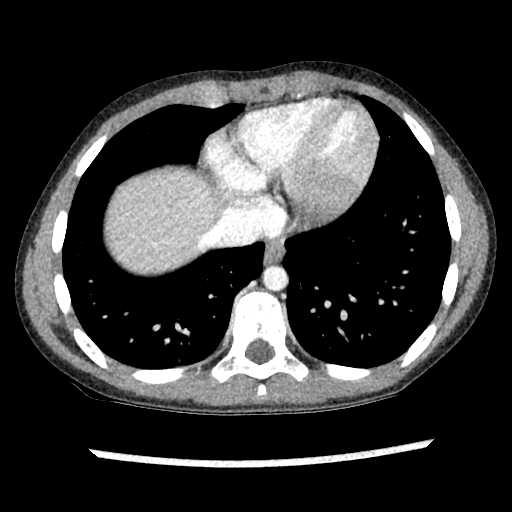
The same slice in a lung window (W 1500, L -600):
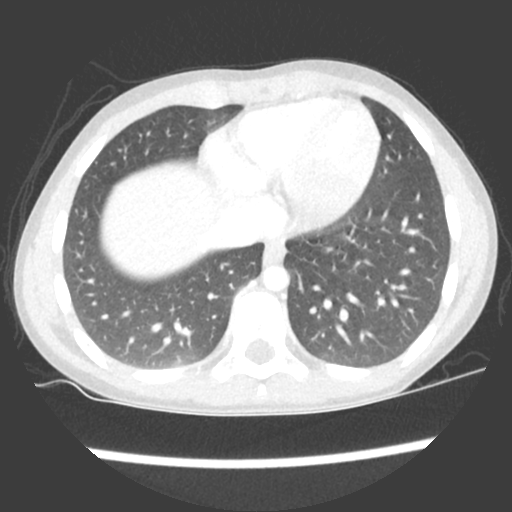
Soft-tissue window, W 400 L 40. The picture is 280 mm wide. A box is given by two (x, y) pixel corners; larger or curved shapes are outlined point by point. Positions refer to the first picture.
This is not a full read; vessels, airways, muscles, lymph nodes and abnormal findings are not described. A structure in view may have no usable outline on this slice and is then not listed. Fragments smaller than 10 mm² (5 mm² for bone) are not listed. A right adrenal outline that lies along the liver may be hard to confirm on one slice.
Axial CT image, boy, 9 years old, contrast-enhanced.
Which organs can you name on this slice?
Right lung, liver, heart, spinal canal, esophagus and left lung.
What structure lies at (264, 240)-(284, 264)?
Esophagus.
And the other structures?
Right lung: outline (227, 104) (238, 104) (242, 108) (205, 136) (194, 159) (151, 165) (113, 186) (101, 213) (101, 248) (110, 262) (124, 274) (138, 280) (154, 280) (187, 268) (208, 253) (258, 242) (263, 245) (261, 270) (235, 292) (227, 326) (213, 350) (203, 358) (190, 362) (178, 355) (170, 363) (152, 363) (150, 367) (121, 361) (109, 355) (87, 333) (76, 314) (64, 276) (64, 241) (78, 185) (101, 150) (136, 120) (167, 106) (214, 110) with a hole (176, 319) (192, 332) (189, 345) (187, 338) (173, 329) with a hole (157, 322) (162, 324) (162, 328) (152, 332) (151, 326)
Liver: outline (161, 167) (185, 167) (204, 175) (219, 193) (221, 206) (215, 223) (197, 241) (196, 252) (191, 259) (167, 272) (140, 273) (124, 266) (110, 253) (104, 236) (105, 217) (121, 183)
Heart: outline (318, 97) (344, 98) (363, 107) (378, 135) (373, 165) (357, 197) (336, 218) (317, 227) (270, 237) (247, 209) (223, 206) (219, 189) (200, 166) (200, 153) (210, 134) (253, 110)
Spinal canal: (245, 339)-(275, 364)
Left lung: outline (363, 96) (386, 106) (397, 116) (429, 157) (443, 197) (449, 258) (437, 310) (421, 332) (396, 357) (376, 365) (355, 367) (317, 357) (298, 340) (288, 318) (290, 274) (284, 266) (284, 257) (288, 251) (288, 240) (333, 224) (358, 201) (370, 181) (381, 138) (372, 114) (361, 101) with a hole (405, 217) (408, 219) (406, 228) (417, 229) (417, 234) (412, 236) (401, 230) (401, 221) with a hole (393, 283) (402, 283) (406, 288) (392, 290) (390, 286) with a hole (348, 291) (358, 299) (358, 304) (353, 304) (345, 296) with a hole (326, 297) (332, 302) (328, 310) (323, 306) with a hole (342, 307) (348, 311) (344, 322) (338, 317) with a hole (338, 323) (350, 340) (348, 344) (335, 328)
Bones: (52, 212)-(67, 251); (54, 276)-(69, 312); outline (76, 330) (80, 330) (83, 332) (99, 349) (105, 359) (105, 366) (102, 367) (97, 364) (80, 347) (74, 336) (74, 332); outline (102, 137) (104, 138) (104, 141) (97, 154) (83, 172) (79, 175) (77, 174) (76, 168) (83, 155) (97, 140); (134, 368)-(181, 383); outline (247, 294) (268, 294) (279, 303) (285, 326) (285, 346) (296, 361) (307, 370) (301, 379) (282, 371) (267, 377) (236, 373) (223, 381) (212, 374) (214, 368) (230, 351) (234, 340) (232, 327) (235, 305) with a hole (256, 337) (267, 340) (275, 350) (275, 355) (269, 361) (259, 365) (250, 361) (244, 354) (246, 346); (258, 386)-(265, 394); (328, 364)-(367, 379); outline (430, 326) (435, 327) (435, 332) (430, 342) (416, 358) (405, 365) (403, 363) (403, 360) (408, 350) (422, 333); outline (406, 115) (414, 119) (430, 139) (433, 146) (433, 151) (431, 153) (424, 148) (408, 125) (405, 118); (442, 265)-(457, 303); (446, 196)-(461, 239)
Skin surface: outline (312, 60) (359, 66) (394, 82) (444, 128) (480, 180) (495, 224) (495, 261) (485, 301) (464, 335) (416, 380) (390, 397) (307, 413) (208, 415) (138, 407) (95, 393) (55, 367) (35, 346) (20, 318) (14, 283) (16, 260) (24, 230) (40, 195) (82, 130) (112, 101) (155, 80) (196, 71) (258, 70)